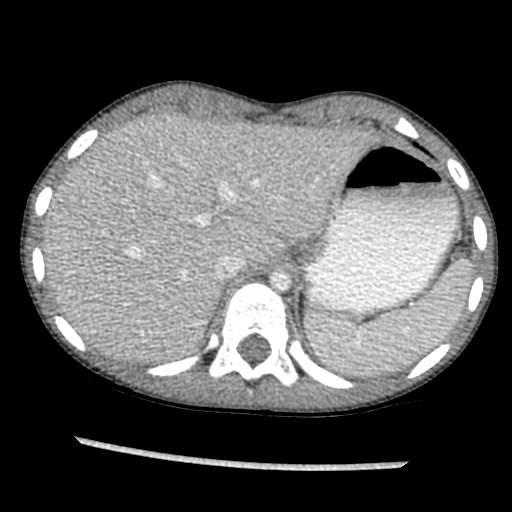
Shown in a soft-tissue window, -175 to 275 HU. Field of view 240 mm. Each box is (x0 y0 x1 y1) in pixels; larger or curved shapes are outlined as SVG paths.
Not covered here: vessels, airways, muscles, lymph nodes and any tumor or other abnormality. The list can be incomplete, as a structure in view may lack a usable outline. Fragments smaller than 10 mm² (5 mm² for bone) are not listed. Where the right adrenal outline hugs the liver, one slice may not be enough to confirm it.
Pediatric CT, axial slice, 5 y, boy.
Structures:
The spinal canal is at (239 334 270 365). Liver at outline M158 110H174L214 123L352 126L371 130L374 135L342 173L320 225L304 244L256 261L234 274L222 290L203 337L183 356L168 363L141 364L100 351L68 322L50 289L44 240L56 194L84 154L123 122Z. Spleen: outline M461 257L468 258L473 268L459 314L437 344L415 362L379 376H358L329 366L312 349L304 331L305 317L310 310H323L359 320H372L403 310L427 293L447 267Z. Stomach at outline M379 141L402 144L425 156L444 173L460 209V224L454 243L432 281L407 301L368 313L316 306L305 292V262L344 176L362 153Z. The bones are at (32 248 44 281); (35 187 52 215); (55 316 84 350); (68 130 97 158); outline M195 356L197 357V359L194 363L189 368L177 374L161 376L154 375L148 371L159 365H164Z; (208 334 218 347); outline M253 283L274 292L284 305L288 335L284 350L297 375L289 385H285L272 373L249 379L235 370L217 377L210 374V367L224 341L222 330L229 302L239 289Z with a hole M255 331L268 340L271 353L252 369L236 351V346L242 338Z; outline M296 340L299 342L303 352L311 361L319 367L342 378L352 385L347 388H335L325 385L314 379L300 365L289 351L292 342Z; (395 118 417 137); outline M442 344H448L449 347L445 354L436 363L419 375L414 377H408L412 370L422 359Z; (447 159 468 189); (468 277 483 310); (473 216 486 250). Skin surface: outline M175 80L202 82L266 101H288L337 91L372 93L413 111L454 146L475 176L489 205L497 237L498 263L495 289L477 330L443 371L401 397L336 415L291 417L271 413H224L177 408L152 400L93 373L62 348L40 318L22 272L20 234L28 196L55 153L94 114L134 90Z.